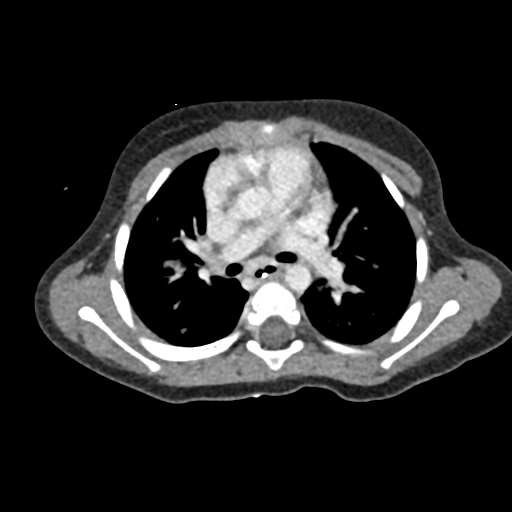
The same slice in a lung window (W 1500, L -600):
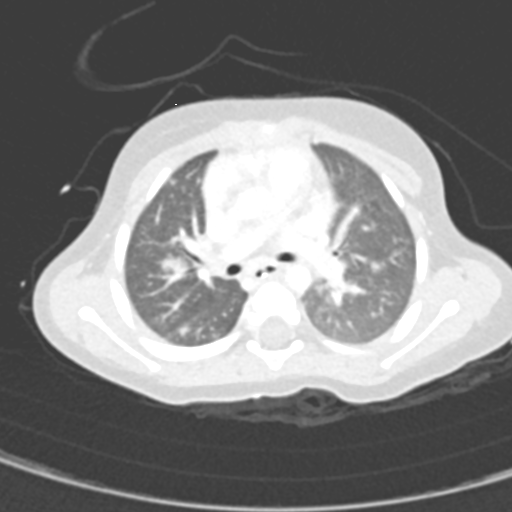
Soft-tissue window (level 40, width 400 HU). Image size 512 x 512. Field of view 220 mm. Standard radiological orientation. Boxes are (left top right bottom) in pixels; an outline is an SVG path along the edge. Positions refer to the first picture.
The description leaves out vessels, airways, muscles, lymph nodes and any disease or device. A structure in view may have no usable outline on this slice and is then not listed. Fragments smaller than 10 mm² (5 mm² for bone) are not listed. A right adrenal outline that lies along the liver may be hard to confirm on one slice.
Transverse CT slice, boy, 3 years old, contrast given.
Outlined structures:
[{"structure": "spinal canal", "location": ["outline M271 316L281 317L290 328L291 336L288 342L282 346H267L261 339V326Z"]},
{"structure": "right lung", "location": ["outline M205 152L213 154L199 187L205 227L201 233L193 216V236L180 227L172 238L173 242H180L194 259L189 264L179 257H168L161 264L171 272L166 277L169 283L183 277L192 268L197 277L210 287L216 277L236 280L247 293V298L228 333L200 345H180L154 331L136 311L126 287V251L139 216L158 191L185 162Z", "(226 264 240 275)"]},
{"structure": "left lung", "location": ["outline M321 141L343 146L368 162L407 215L415 235L416 281L409 305L388 332L364 345H349L325 337L312 326L300 303L301 295L316 277L322 276L336 283L342 272V265L330 251L326 233L333 203L312 151V145Z"]},
{"structure": "heart", "location": ["outline M290 143L300 144L311 152L331 194V212L320 234L311 238L240 239L220 243L212 240L206 230L204 187L210 167L227 154Z"]},
{"structure": "esophagus", "location": ["(252 264 281 280)"]},
{"structure": "bones", "location": ["outline M85 306L91 308L104 324L120 340L143 357L156 363L159 366V368L155 371H152L144 362L127 351L99 326L89 320L83 319L78 312L81 308Z", "(110 280 133 326)", "(115 225 129 269)", "outline M234 334H237L236 338L224 350L208 357L194 360L174 361L163 359L150 352L141 342V339L144 338L170 346L193 348L212 344Z", "outline M165 168L169 169L167 176L153 195L148 199L147 194L152 184Z", "outline M266 284L280 286L291 294L295 301V309L299 313V320L297 323L291 324L279 314L269 315L257 325L251 324L249 322L247 315L251 312L254 314L256 312L251 301L258 290Z", "outline M251 340L256 342L262 350L266 351L285 350L296 340L300 341L302 343V346L299 350L289 355L277 369H273L263 358L251 351L247 347L248 342Z", "(325 341 358 353)", "outline M450 300H454L458 304V309L455 313L441 320L423 338L396 358L388 367L386 368L382 366L381 364L384 360L400 351L423 333L436 318L443 305Z", "(383 175 403 205)", "(392 302 420 341)", "(416 239 427 281)"]},
{"structure": "skin surface", "location": ["outline M302 98L340 99L371 106L394 117L418 137L435 163L445 206L453 224L469 240L510 264L509 342L406 391L377 400L356 401L320 389H303L244 399L171 402L96 373L68 356L48 338L35 308L39 282L49 266L93 218L120 154L137 132L159 116L193 104L220 100Z"]}]